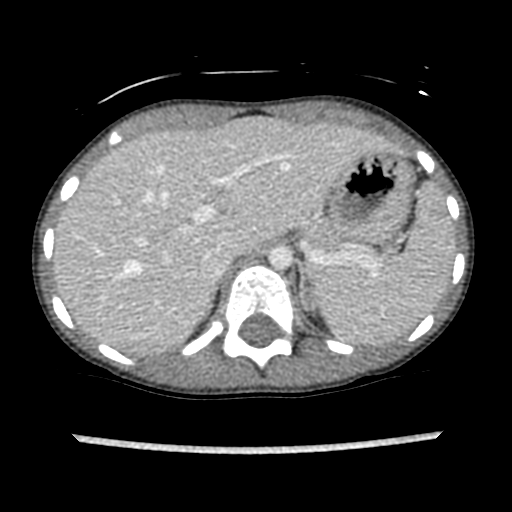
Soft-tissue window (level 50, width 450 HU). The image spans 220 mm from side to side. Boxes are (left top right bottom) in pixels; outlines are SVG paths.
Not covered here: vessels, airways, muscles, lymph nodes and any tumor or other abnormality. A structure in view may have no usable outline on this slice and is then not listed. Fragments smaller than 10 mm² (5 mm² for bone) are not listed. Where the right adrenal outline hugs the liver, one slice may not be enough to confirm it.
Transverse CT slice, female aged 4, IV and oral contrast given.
Outlined structures:
Spinal canal: (240 314 278 348)
Liver: outline M251 116L271 117L294 125L316 121L344 124L390 140L401 146L406 154L373 149L351 159L335 179L320 211L312 220L294 231L247 249L229 263L214 282L201 315L178 345L154 353H132L113 349L98 341L70 313L55 276L57 229L74 194L104 156L142 134L152 131H210Z
Spleen: outline M428 184L440 192L453 230L451 268L440 298L415 328L394 341L380 345L344 341L321 312L315 297L316 286L334 276L371 274L400 252L416 222L420 190Z
Stomach: outline M370 153L399 157L407 163L411 173V197L406 221L395 236L380 244L358 243L342 236L334 227L329 213V200L340 176L352 162Z
Large intestine: (415 169 430 184)
Right adrenal gland: outline M214 289H219L215 294L211 311L205 321L200 324L203 314L210 302L211 295Z
Bones: (43 228 54 258); (52 296 73 327); (60 176 79 200); (99 344 132 364); (110 132 121 143); (182 321 222 355); outline M253 266H263L285 282L293 316L290 333L262 311H255L240 324L237 335L252 347L264 348L277 339H285L289 342L291 350L289 354L272 355L262 366L246 355L232 357L224 350V340L229 329L226 308L232 285L241 272Z; (327 340 352 354); (408 315 433 340); (417 151 434 172); (446 196 458 218); (453 254 464 283)
Skin surface: outline M318 94L364 100L399 118L439 154L465 195L474 237L471 276L457 312L427 347L391 371L332 389L311 393L187 395L147 387L109 373L83 359L59 337L46 318L36 293L32 273L33 235L50 188L88 142L124 114L161 100L253 101Z